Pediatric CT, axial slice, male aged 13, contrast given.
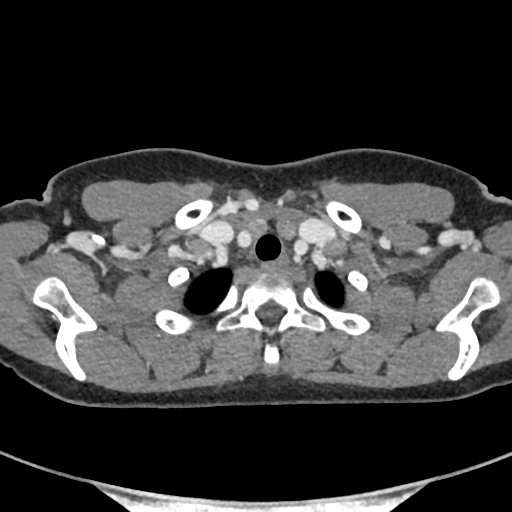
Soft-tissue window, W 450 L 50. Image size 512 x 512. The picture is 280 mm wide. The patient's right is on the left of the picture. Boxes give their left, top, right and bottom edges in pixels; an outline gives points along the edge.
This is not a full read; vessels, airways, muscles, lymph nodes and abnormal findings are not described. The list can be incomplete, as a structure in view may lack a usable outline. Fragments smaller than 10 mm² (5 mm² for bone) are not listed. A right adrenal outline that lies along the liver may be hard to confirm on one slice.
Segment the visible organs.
The spinal canal is at left=256, top=301, right=283, bottom=326. Right lung at left=186, top=270, right=231, bottom=311. Left lung: left=316, top=272, right=343, bottom=305. Esophagus at left=260, top=252, right=288, bottom=269. The bones are at outline (48, 278) (56, 278) (61, 281) (72, 299) (96, 325) (94, 330) (82, 331) (74, 338) (76, 360) (85, 374) (85, 378) (82, 380) (72, 374) (62, 361) (55, 347) (60, 328) (59, 319) (51, 310) (33, 301) (36, 288); left=156, top=310, right=190, bottom=334; left=168, top=267, right=188, bottom=286; left=175, top=199, right=212, bottom=229; outline (255, 284) (264, 286) (269, 290) (278, 287) (284, 289) (290, 288) (295, 295) (298, 305) (305, 311) (320, 318) (325, 327) (322, 330) (318, 330) (289, 325) (285, 329) (280, 330) (279, 326) (282, 318) (288, 311) (285, 306) (271, 297) (261, 303) (254, 311) (254, 315) (262, 327) (261, 329) (252, 327) (235, 327) (225, 330) (217, 329) (220, 321) (226, 319) (227, 316) (240, 308) (245, 291); left=218, top=286, right=237, bottom=311; left=264, top=345, right=278, bottom=363; outline (307, 288) (309, 288) (315, 298) (327, 308) (337, 312) (353, 313) (361, 316) (368, 322) (368, 328) (362, 333) (354, 335) (348, 333) (343, 329) (335, 327) (325, 315) (309, 307) (305, 303) (303, 296); left=326, top=201, right=361, bottom=232; left=348, top=271, right=367, bottom=291; outline (477, 278) (484, 278) (495, 285) (498, 290) (499, 301) (495, 305) (480, 311) (471, 321) (471, 327) (479, 347) (477, 355) (459, 378) (451, 379) (448, 376) (448, 372) (458, 358) (460, 338) (455, 332) (447, 330) (438, 331) (436, 327) (464, 298) (470, 284). The skin surface is at outline (142, 148) (183, 148) (257, 164) (288, 162) (348, 148) (381, 148) (447, 164) (470, 174) (497, 194) (510, 197) (510, 384) (439, 403) (343, 402) (329, 405) (241, 404) (183, 409) (145, 406) (112, 409) (63, 401) (2, 367) (1, 205) (35, 196) (65, 168).